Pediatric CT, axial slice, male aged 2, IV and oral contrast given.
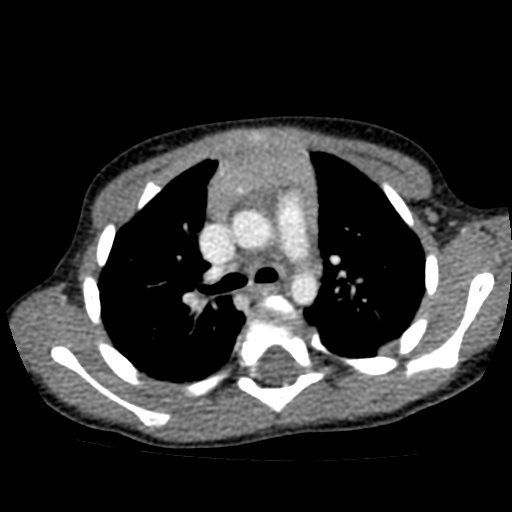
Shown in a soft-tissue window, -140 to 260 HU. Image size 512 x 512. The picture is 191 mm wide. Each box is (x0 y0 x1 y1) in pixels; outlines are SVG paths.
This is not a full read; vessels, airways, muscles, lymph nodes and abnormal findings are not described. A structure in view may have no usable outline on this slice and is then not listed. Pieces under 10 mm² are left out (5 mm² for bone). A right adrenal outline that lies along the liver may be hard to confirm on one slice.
On this slice:
[{"structure": "spinal canal", "location": ["outline M272 346H280L286 349L294 358L296 374L293 380L289 383L278 386L270 385L263 382L258 376V359L266 349Z"]},
{"structure": "right lung", "location": ["outline M206 161L213 162L215 167L205 184L201 225L191 230L187 221L181 223L183 234L195 244V250L205 264L194 285L179 297L185 316L192 321L186 334L189 337L194 332L198 319L208 307L217 312L219 302L225 299L242 315L243 321L229 353L215 368L206 367L176 379L173 375L175 370L170 365L159 377L135 364L115 344L102 315L100 280L121 229L172 181Z"]},
{"structure": "left lung", "location": ["outline M317 154L345 162L374 184L415 236L423 254V291L410 319L397 334L385 336L366 354L357 349L332 351L322 341L319 328L306 317L307 310L318 303L322 287L328 282L324 278L329 267L336 270L330 278L333 281L331 295L337 302H355L357 287L365 280L360 275L351 277L350 268L342 256L333 251L326 256L320 246L319 180L314 163Z"]},
{"structure": "thymus", "location": ["outline M254 149L299 150L306 155L316 194L315 235H312L308 221L304 192L301 187L295 185L270 184L258 187L243 195L226 219L217 220L208 216V186L220 166L221 159Z"]},
{"structure": "esophagus", "location": ["(247 282 284 299)"]},
{"structure": "bones", "location": ["outline M56 346L66 348L75 357L78 363L91 378L121 400L151 412L166 414L169 416L168 419L161 424H145L133 411L102 393L76 371L56 361L51 355L52 349Z", "(83 277 99 322)", "(97 225 114 265)", "outline M102 343L113 348L131 364L135 370V376L138 383L133 384L124 380L109 366L99 349V345Z", "(138 182 159 207)", "(188 376 220 395)", "outline M309 373H320L322 374V376L318 380L304 387L278 411L243 390L238 384L241 378H248L261 389L282 388L284 386L293 385L301 375Z", "outline M256 320L277 327H283L292 338H299L305 345L309 364L305 366L300 364L282 345L274 343L268 346L254 363L247 365L244 362L241 350L250 326Z", "(263 296 292 313)", "(313 336 322 348)", "(347 356 396 374)", "outline M385 184L388 185L405 204L411 215L413 221L412 224H409L402 217L390 201L384 190Z", "(400 319 426 353)", "outline M484 272L491 274L494 282L491 290L463 333L456 363L448 368L434 367L408 375L406 373L408 369L407 365L412 360L436 350L453 335L464 317L471 281L478 274Z", "(425 255 438 294)"]},
{"structure": "skin surface", "location": ["outline M273 115L344 117L393 130L425 150L450 185L464 198L510 213L511 282L507 303L510 310L479 376L456 395L387 425L294 435L229 448L155 447L86 427L61 414L34 383L16 344L10 317L18 299L38 283L61 257L94 177L120 152L150 136L193 124Z"]}]